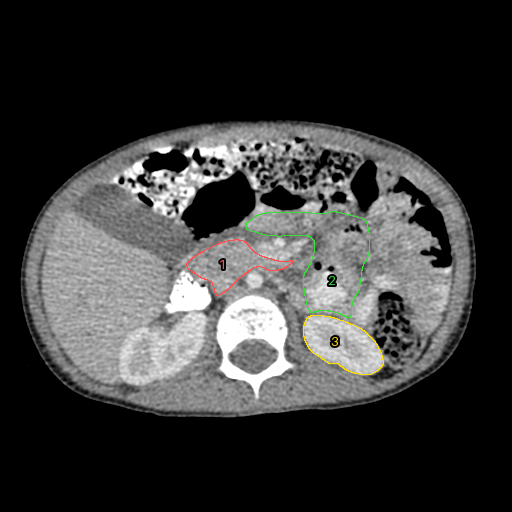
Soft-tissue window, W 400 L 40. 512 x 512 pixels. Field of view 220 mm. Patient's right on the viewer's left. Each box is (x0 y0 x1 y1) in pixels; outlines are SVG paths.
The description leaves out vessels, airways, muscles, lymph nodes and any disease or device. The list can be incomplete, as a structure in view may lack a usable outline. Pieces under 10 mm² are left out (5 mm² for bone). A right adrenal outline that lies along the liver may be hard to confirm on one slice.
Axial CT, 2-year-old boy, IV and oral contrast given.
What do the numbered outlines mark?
1: duodenum
2: small intestine
3: left kidney
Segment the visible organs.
Liver: outline M67 206L113 238L152 253L165 263L168 270V294L159 315L127 331L117 346L116 368L122 380L118 384L102 383L77 367L58 343L46 319L40 291L44 254L54 224Z; outline M246 127L276 128L281 131L280 133L273 136H251L214 146H205L201 141L204 137L212 134L226 130Z
Gallbladder: outline M99 185L117 186L144 209L159 216L181 221L191 236L192 247L175 262H170L151 249L130 243L92 223L78 212L76 202L88 190Z
Duodenum: outline M234 239L243 240L262 256L279 261H293L278 270H268L260 266L254 267L224 292L216 295L212 283L189 270L186 263L203 250L220 242Z
Small intestine: outline M330 211L363 218L369 232V252L362 267L359 290L352 301L350 317L327 310L310 312L307 308L303 275L314 251V241L309 236L265 235L246 229V222L261 213Z
Large intestine: outline M281 136H300L336 144L378 160L417 184L443 211L454 253L450 288L437 327L408 365L393 369L378 341L354 319L366 266L373 255L372 228L363 214L338 208L262 209L235 227L197 241L183 220L146 207L125 188L112 183L116 174L133 166L145 153L162 146L189 142L212 149L247 139Z; outline M182 272H187L194 278L204 282L208 286L213 299L211 303L205 308L187 307L171 315H167L165 308L170 297L172 283L174 278Z
Right kidney: outline M186 311H200L206 317L203 344L194 359L178 372L157 381L134 384L124 380L119 367V351L124 338L137 328L164 323Z
Left kidney: outline M310 315L334 317L364 330L377 344L383 359L382 366L371 374H359L348 371L337 363H328L313 353L308 348L303 336L304 322Z
Skeleton: outline M250 295L269 300L281 313L286 328L282 348L283 357L291 365L279 375L264 379L259 385L257 396L249 382L228 377L220 369L224 357L217 339L218 323L222 314L232 303Z with a hole M252 337L266 340L279 352L278 358L258 374L246 373L227 359V354L240 341Z
Outer skin contour: outline M232 119L311 121L366 132L412 151L452 187L471 225L475 282L464 332L451 355L435 371L393 395L350 407L237 417H176L145 413L91 399L69 388L50 370L30 335L21 297L24 250L44 204L73 174L122 145L181 126Z